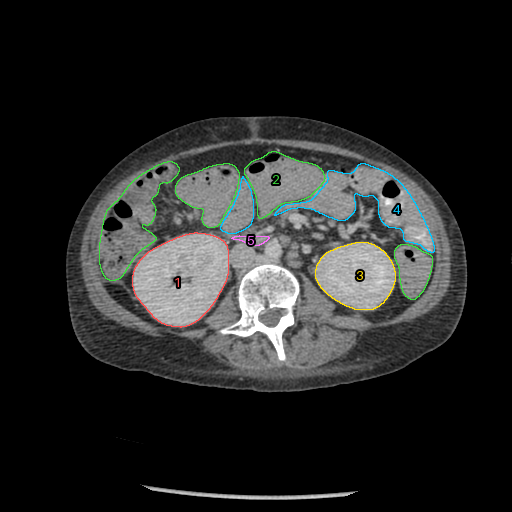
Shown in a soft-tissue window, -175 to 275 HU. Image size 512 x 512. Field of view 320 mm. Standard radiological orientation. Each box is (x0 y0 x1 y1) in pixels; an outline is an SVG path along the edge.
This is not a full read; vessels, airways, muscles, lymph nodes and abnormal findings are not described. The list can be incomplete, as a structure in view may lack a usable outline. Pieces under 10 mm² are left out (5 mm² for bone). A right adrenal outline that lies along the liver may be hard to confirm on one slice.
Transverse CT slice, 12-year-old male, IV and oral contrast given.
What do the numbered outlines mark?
1: right kidney
2: large intestine
3: left kidney
4: small intestine
5: duodenum
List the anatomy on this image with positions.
Duodenum: outline M239 235L268 236L269 238L259 245H251L241 240L231 238Z
Small intestine: outline M242 176L251 190L253 199V218L251 224L245 229L236 233H227L222 231L220 229V226L232 207L238 194Z; outline M360 163L387 172L403 185L425 221L433 241V252L419 244L405 241L399 228L385 225L378 214V201L372 195L362 196L356 193L355 210L345 220H337L303 207L291 208L274 215L285 204L310 200L327 181L328 170L350 173Z
Large intestine: outline M167 161L176 163L179 171L171 181L159 185L157 194L151 200L156 209L153 220L148 225H142L156 239L134 257L120 278H105L99 264V242L106 210L135 178Z; outline M223 163L232 164L238 170L237 189L220 223L214 227H207L201 219L203 210L192 207L178 198L175 193V185L181 177L187 174Z; outline M271 151L315 164L321 168L325 178L310 196L298 201L282 203L266 216L259 218L256 197L244 174V168L251 161Z; outline M400 244L415 246L432 256V266L429 278L423 291L415 299H410L405 296L401 288L399 268L394 258V250Z
Right kidney: outline M194 232L210 234L225 242L228 249L227 278L213 304L198 320L181 327L166 325L154 318L136 297L132 286L133 271L148 251Z
Left kidney: outline M355 242H368L379 247L389 257L394 267L393 287L384 302L373 309H354L340 303L328 295L315 278L316 265L326 252Z
Skeleton: outline M264 264H272L287 270L298 284V294L291 306L294 322L286 327L281 335L285 356L282 360L278 357L272 341L264 332L257 330L250 335L241 336L221 331L227 326L234 325L242 317L239 305L242 279L248 272Z with a hole M265 305L284 307L287 310L278 324L272 328L264 325L257 318Z
Outer skin contour: outline M223 116H293L333 124L390 150L433 186L457 222L467 266L461 315L452 333L439 346L385 375L301 391H256L183 383L110 365L83 347L72 325L66 288L68 241L82 206L108 172L146 142L184 124Z